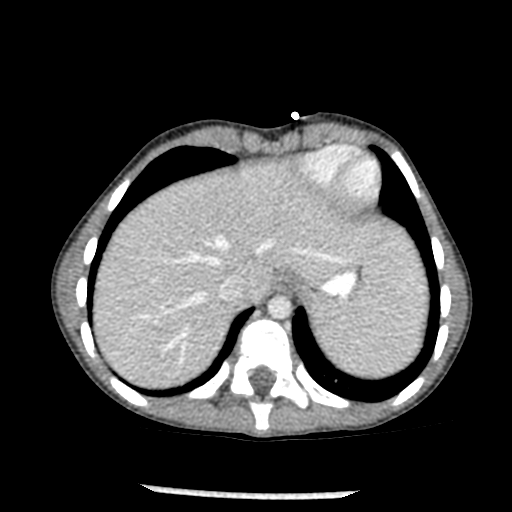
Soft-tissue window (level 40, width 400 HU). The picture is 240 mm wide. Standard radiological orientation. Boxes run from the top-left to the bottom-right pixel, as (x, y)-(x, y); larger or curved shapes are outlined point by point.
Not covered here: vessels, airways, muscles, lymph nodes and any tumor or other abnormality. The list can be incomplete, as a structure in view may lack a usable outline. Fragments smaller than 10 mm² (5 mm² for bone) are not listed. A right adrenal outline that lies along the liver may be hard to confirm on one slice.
CT, axial slice, 7-year-old female, with intravenous and oral contrast.
On this slice:
- Right lung: outline (179, 146) (214, 148) (232, 156) (234, 161) (172, 181) (129, 210) (117, 223) (105, 244) (95, 271) (90, 294) (89, 279) (92, 263) (98, 242) (110, 216) (142, 171) (154, 159); outline (247, 310) (249, 310) (250, 312) (239, 328) (233, 346) (229, 353) (222, 360) (217, 370) (210, 377) (201, 382) (201, 379) (204, 379) (202, 376) (203, 374) (210, 368) (221, 351) (234, 320) (240, 314)
- Liver: outline (258, 162) (274, 162) (291, 170) (315, 198) (345, 217) (354, 220) (384, 219) (395, 223) (411, 241) (423, 275) (415, 277) (405, 269) (378, 258) (343, 267) (312, 283) (305, 282) (295, 269) (279, 269) (270, 291) (231, 318) (211, 359) (200, 372) (162, 387) (142, 386) (121, 376) (103, 354) (94, 328) (98, 277) (116, 231) (137, 207) (170, 186)
- Spinal canal: (249, 366)-(276, 393)
- Esophagus: (275, 271)-(300, 292)
- Left lung: outline (374, 148) (382, 150) (398, 168) (421, 214) (437, 276) (439, 315) (433, 349) (415, 378) (390, 397) (364, 401) (334, 393) (312, 377) (296, 349) (292, 321) (297, 309) (302, 308) (323, 356) (337, 370) (366, 381) (378, 381) (398, 374) (415, 361) (424, 346) (431, 301) (427, 270) (408, 230) (383, 210) (380, 201) (382, 164)
- Heart: outline (337, 144) (358, 147) (369, 153) (379, 165) (380, 179) (375, 205) (367, 215) (348, 215) (331, 206) (311, 190) (294, 167) (293, 160) (301, 153)
- Spleen: outline (375, 262) (391, 266) (413, 279) (423, 290) (426, 311) (421, 340) (412, 358) (392, 373) (365, 377) (346, 371) (330, 358) (312, 324) (307, 300) (313, 294) (336, 300) (352, 297) (360, 287) (364, 268)
- Stomach: (317, 267)-(359, 297)
- Bones: (76, 278)-(86, 306); (81, 322)-(94, 357); (84, 237)-(96, 263); (108, 180)-(128, 210); (111, 378)-(146, 405); outline (225, 362) (229, 367) (227, 376) (213, 394) (204, 398) (190, 397) (190, 393) (213, 378) (218, 373); outline (258, 320) (276, 323) (285, 332) (289, 345) (291, 374) (306, 394) (307, 404) (304, 407) (284, 395) (274, 397) (271, 395) (270, 391) (276, 381) (277, 372) (262, 363) (246, 372) (253, 390) (250, 395) (232, 391) (234, 368) (242, 355) (240, 346) (243, 332) (250, 324); (251, 403)-(271, 429); outline (299, 365) (303, 367) (307, 374) (319, 386) (326, 391) (345, 400) (348, 404) (345, 407) (338, 408) (314, 401) (296, 375) (296, 370); outline (395, 152) (398, 152) (400, 154) (411, 171) (417, 184) (417, 188) (420, 194) (419, 197) (417, 197) (414, 194) (406, 177) (392, 157) (392, 155); (393, 378)-(423, 405); (432, 237)-(443, 268); (434, 325)-(448, 359); (440, 285)-(450, 316)
- Skin surface: outline (314, 113) (351, 116) (390, 137) (413, 167) (463, 259) (471, 287) (471, 316) (464, 340) (444, 376) (416, 405) (380, 425) (276, 441) (165, 425) (145, 418) (112, 399) (93, 382) (74, 356) (52, 306) (54, 265) (74, 227) (149, 143) (174, 128) (212, 119) (274, 126)